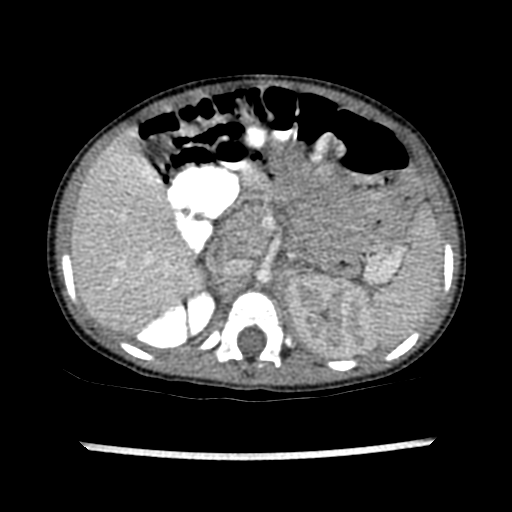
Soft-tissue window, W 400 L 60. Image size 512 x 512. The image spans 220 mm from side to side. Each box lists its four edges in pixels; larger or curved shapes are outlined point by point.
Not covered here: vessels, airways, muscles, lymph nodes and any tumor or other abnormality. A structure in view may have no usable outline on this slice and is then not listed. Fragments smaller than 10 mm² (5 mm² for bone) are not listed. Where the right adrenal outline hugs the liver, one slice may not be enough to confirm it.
CT, axial slice, female under 2 years old, with intravenous and oral contrast.
Structures:
[{"structure": "liver", "location": ["outline (128, 128) (136, 129) (139, 134) (143, 159) (163, 188) (175, 232) (190, 265) (186, 291) (181, 300) (138, 330) (123, 332) (99, 323) (82, 301) (74, 268) (72, 219) (78, 194) (92, 167) (106, 148)"]},
{"structure": "small intestine", "location": ["outline (257, 86) (282, 87) (291, 90) (296, 90) (300, 92) (311, 92) (312, 93) (319, 93) (332, 96) (337, 98) (347, 105) (351, 106) (357, 110) (374, 118) (379, 122) (394, 130) (400, 135) (411, 152) (423, 185) (423, 193) (419, 199) (416, 211) (409, 225) (407, 238) (403, 242) (400, 243) (398, 242) (397, 243) (374, 244) (368, 250) (366, 254) (361, 272) (356, 276) (347, 276) (340, 273) (335, 273) (326, 269) (323, 269) (309, 261) (294, 256) (290, 250) (289, 234) (288, 233) (288, 222) (280, 207) (275, 203) (262, 199) (257, 201) (249, 202) (231, 213) (221, 222) (225, 233) (227, 235) (228, 247) (229, 248) (229, 260) (224, 265) (228, 260) (228, 246) (226, 242) (226, 236) (221, 231) (216, 231) (213, 234) (211, 240) (208, 243) (205, 249) (204, 253) (204, 261) (205, 263) (211, 268) (218, 268) (220, 267) (213, 274) (211, 279) (211, 293) (213, 299) (213, 307) (214, 309) (211, 321) (208, 326) (203, 331) (195, 336) (170, 347) (160, 347) (159, 346) (153, 346) (148, 344) (144, 344) (137, 340) (136, 338) (137, 330) (139, 328) (145, 326) (147, 324) (160, 318) (163, 315) (173, 310) (178, 306) (184, 298) (186, 293) (186, 289) (188, 284) (188, 279) (190, 274) (190, 269) (192, 265) (192, 262) (189, 251) (180, 237) (174, 225) (174, 221) (170, 205) (162, 186) (162, 183) (160, 179) (152, 171) (152, 164) (155, 161) (156, 157) (162, 152) (163, 146) (158, 140) (154, 140) (153, 139) (150, 140) (147, 143) (142, 141) (138, 135) (138, 127) (140, 123) (147, 117) (158, 112) (163, 112) (166, 110) (171, 109) (184, 102) (199, 96) (205, 94) (210, 94) (214, 92) (241, 90)"]},
{"structure": "gallbladder", "location": ["left=147, top=136, right=167, bottom=160"]},
{"structure": "duodenum", "location": ["left=205, top=232, right=227, bottom=267"]},
{"structure": "pancreas", "location": ["left=220, top=203, right=262, bottom=257"]},
{"structure": "spinal canal", "location": ["left=237, top=326, right=266, bottom=357"]},
{"structure": "left kidney", "location": ["outline (316, 274) (347, 278) (361, 288) (378, 334) (378, 342) (370, 353) (324, 356) (300, 340) (288, 302) (288, 287) (297, 276)"]},
{"structure": "large intestine", "location": ["left=364, top=246, right=402, bottom=285"]},
{"structure": "spleen", "location": ["outline (425, 198) (435, 214) (440, 233) (434, 304) (429, 317) (416, 332) (384, 350) (379, 342) (372, 293) (398, 272) (412, 221)"]},
{"structure": "bones", "location": ["left=62, top=255, right=75, bottom=298", "left=122, top=343, right=151, bottom=359", "outline (248, 292) (265, 296) (273, 305) (278, 325) (283, 334) (277, 353) (280, 362) (278, 367) (273, 361) (260, 359) (260, 355) (266, 346) (267, 336) (256, 323) (245, 326) (237, 333) (236, 343) (242, 355) (240, 359) (230, 358) (220, 361) (216, 354) (222, 343) (220, 340) (210, 348) (202, 349) (201, 347) (215, 331) (220, 335) (222, 334) (235, 301)", "left=328, top=360, right=355, bottom=370", "left=386, top=333, right=417, bottom=360", "left=444, top=245, right=453, bottom=289"]},
{"structure": "skin surface", "location": ["outline (267, 74) (333, 84) (368, 96) (408, 122) (429, 145) (451, 183) (465, 234) (465, 277) (449, 324) (424, 354) (396, 373) (366, 383) (307, 393) (234, 391) (162, 381) (107, 359) (89, 347) (68, 324) (48, 275) (48, 218) (66, 169) (101, 128) (161, 92) (202, 80)"]}]